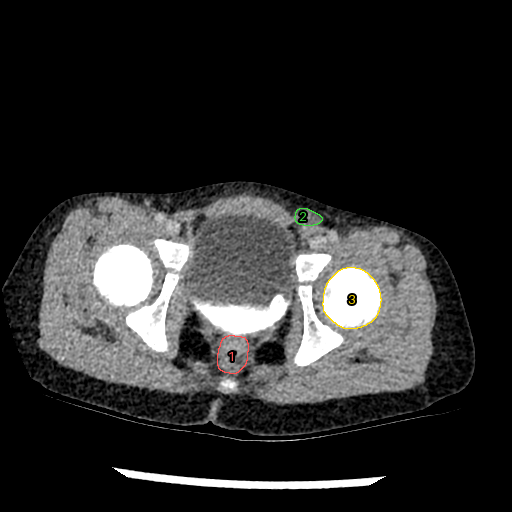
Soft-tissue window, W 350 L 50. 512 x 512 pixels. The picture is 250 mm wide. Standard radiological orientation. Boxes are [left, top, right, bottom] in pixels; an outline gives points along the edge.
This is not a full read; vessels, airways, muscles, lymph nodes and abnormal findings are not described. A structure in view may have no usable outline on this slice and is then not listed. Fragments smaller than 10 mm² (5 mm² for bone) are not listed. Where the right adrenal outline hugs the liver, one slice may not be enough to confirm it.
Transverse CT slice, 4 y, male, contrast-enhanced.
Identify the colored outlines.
1: rectum
2: gonad (testis)
3: left femoral head
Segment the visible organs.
- Right femoral head: outline 116,244 129,244 139,248 148,257 152,266 153,280 148,296 140,303 130,307 115,307 106,303 99,296 94,286 93,274 97,260 107,249
- Urinary bladder: outline 221,214 266,218 287,228 293,236 295,265 289,307 273,325 254,333 235,335 223,331 203,317 185,294 189,243 205,220
- Rectum: [217, 335, 248, 373]
- Gonad (testis): [294, 208, 322, 225]
- Left femoral head: outline 346,267 360,268 367,272 376,282 380,292 381,301 376,317 366,325 357,328 343,328 333,322 323,311 322,302 326,283 338,270
- Other bones: outline 168,273 176,274 178,279 169,297 165,314 165,335 167,347 163,351 157,351 150,347 126,323 126,317 130,313 144,306 151,305 158,298 165,277; [154, 239, 188, 270]; [223, 381, 233, 387]; outline 300,286 311,286 312,304 316,317 322,324 339,334 343,339 338,346 306,365 298,365 294,360 301,345 304,332 304,310 298,293 298,288; [296, 254, 330, 281]
- Outer skin contour: outline 223,182 257,182 283,188 400,226 432,243 453,274 471,331 474,365 466,384 447,398 412,413 317,433 278,437 139,419 65,397 40,384 22,358 1,298 1,287 44,217 62,202 82,194 174,192